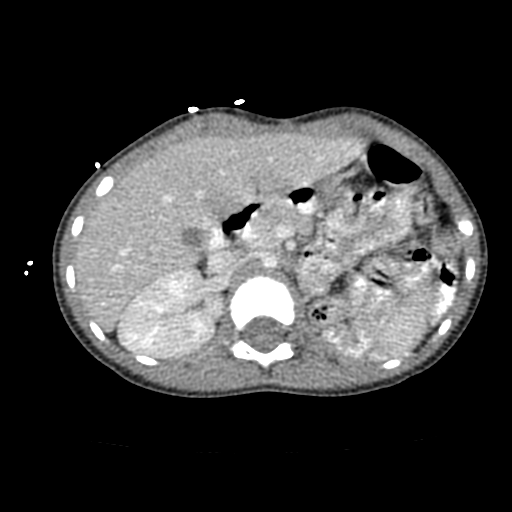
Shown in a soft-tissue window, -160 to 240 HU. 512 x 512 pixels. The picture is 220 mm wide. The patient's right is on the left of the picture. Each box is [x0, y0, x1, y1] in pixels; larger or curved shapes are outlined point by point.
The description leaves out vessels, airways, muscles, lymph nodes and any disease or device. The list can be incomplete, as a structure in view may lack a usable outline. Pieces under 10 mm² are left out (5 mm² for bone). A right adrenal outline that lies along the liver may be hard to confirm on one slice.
Axial CT, female, 4 years old, with intravenous and oral contrast.
On this slice:
- Liver: outline 282,133 351,137 367,143 355,158 321,177 252,197 204,226 183,224 178,230 178,243 184,250 195,253 195,257 143,285 122,306 113,328 106,330 89,309 77,278 80,237 96,206 143,158 171,144 204,136; 42.8 cm²
- Right kidney: outline 185,268 196,269 206,288 221,295 223,310 214,321 214,330 208,340 196,351 170,359 154,358 124,346 118,338 117,324 127,306 154,281; 12.6 cm²
- Gallbladder: [179, 224, 206, 250]; 1.1 cm²
- Duodenum: outline 268,194 275,194 278,198 279,204 263,211 250,221 241,239 241,246 221,249 214,252 209,252 207,250 206,242 208,234 214,224 221,217 243,204; [294, 244, 332, 297]; 6.3 cm²
- Spinal canal: [245, 317, 280, 352]
- Pancreas: outline 273,209 286,209 293,212 306,214 312,222 312,229 307,233 302,233 288,223 280,223 274,228 273,235 281,241 281,248 271,251 258,251 251,245 247,237 248,230 260,215; 3.0 cm²
- Stomach: [280, 175, 347, 213]; 3.1 cm²
- Large intestine: [306, 293, 343, 329]; [364, 140, 425, 186]; outline 422,190 426,190 429,193 437,217 436,220 438,222 451,222 455,226 460,241 460,252 457,256 448,258 435,253 430,246 431,227 416,222 414,217 415,202 418,193; 8.4 cm²
- Small intestine: outline 356,184 389,189 415,186 411,206 411,224 415,234 434,256 443,260 455,258 459,265 457,291 435,326 430,323 430,288 422,282 392,306 372,345 360,357 340,352 321,334 345,315 343,292 350,270 335,276 329,253 314,241 318,221; 25.9 cm²
- Spleen: [378, 286, 428, 353]; 3.9 cm²
- Bones: [66, 266, 74, 287]; [71, 216, 83, 236]; [90, 322, 104, 340]; [96, 176, 113, 196]; [136, 355, 156, 365]; [230, 276, 294, 329]; outline 240,341 261,353 269,353 280,344 287,343 289,344 290,349 293,353 288,358 275,359 267,365 264,365 255,359 245,359 236,357 234,355 232,347; [386, 362, 395, 367]; [438, 319, 450, 334]; [458, 220, 472, 235]; [466, 259, 474, 279]
- Skin surface: outline 204,107 236,107 270,116 291,116 332,107 357,107 394,120 437,153 471,199 483,227 487,252 484,285 475,311 461,335 442,357 401,382 354,395 260,392 197,398 161,393 134,384 104,365 81,344 61,312 52,275 54,239 66,208 90,175 117,152 159,124 183,112